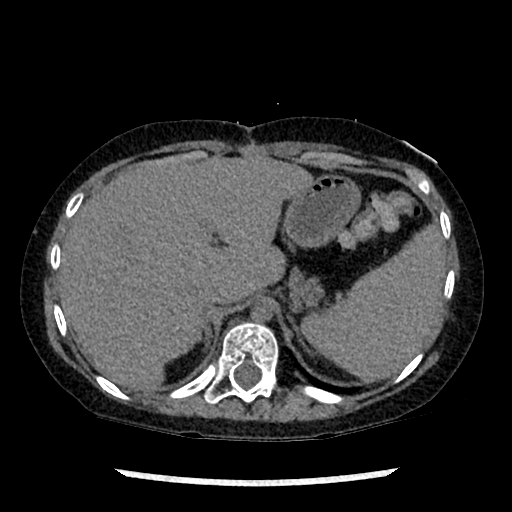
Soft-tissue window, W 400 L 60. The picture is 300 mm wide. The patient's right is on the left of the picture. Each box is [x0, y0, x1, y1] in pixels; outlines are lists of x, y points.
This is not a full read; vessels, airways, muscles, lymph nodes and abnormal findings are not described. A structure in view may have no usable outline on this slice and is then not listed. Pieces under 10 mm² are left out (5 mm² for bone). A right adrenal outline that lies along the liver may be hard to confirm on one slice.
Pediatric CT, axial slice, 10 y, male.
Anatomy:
[{"structure": "liver", "location": ["outline 238,156 288,162 312,176 302,189 280,204 271,243 283,254 283,273 277,280 246,297 204,307 197,339 165,364 164,376 158,384 134,387 113,380 86,352 63,306 60,261 74,219 97,192 127,172 155,165"]},
{"structure": "right adrenal gland", "location": ["[201, 325, 212, 353]"]},
{"structure": "spinal canal", "location": ["[234, 363, 259, 389]"]},
{"structure": "stomach", "location": ["outline 327,174 341,175 353,181 359,189 360,202 351,219 332,240 323,245 303,247 288,235 285,227 286,213 293,200 309,184"]},
{"structure": "left adrenal gland", "location": ["outline 286,315 289,315 293,318 294,323 298,327 302,339 313,353 312,356 310,356 299,344 295,331"]},
{"structure": "pancreas", "location": ["outline 293,266 296,266 301,274 305,277 316,276 319,280 320,285 326,292 317,304 313,307 307,307 304,305 299,296 288,289 289,273"]},
{"structure": "spleen", "location": ["outline 430,222 438,229 445,245 442,291 431,328 420,348 404,365 377,379 360,379 315,349 303,335 300,322 305,315 321,312 340,301 355,281 393,256"]},
{"structure": "large intestine", "location": ["outline 372,189 385,194 388,194 393,189 409,193 420,203 421,215 415,219 407,214 401,215 399,217 399,226 394,232 386,232 380,229 376,238 359,241 352,251 344,250 337,244 336,238 345,228 351,225 356,215 364,210 364,200"]},
{"structure": "skeleton", "location": ["[51, 247, 59, 266]", "[54, 307, 65, 332]", "[66, 196, 80, 215]", "[98, 378, 124, 397]", "outline 248,324 265,328 273,343 275,381 268,395 258,394 250,401 246,401 235,394 229,394 212,402 205,398 204,394 213,383 214,376 202,388 190,395 184,397 172,395 209,367 217,371 220,368 220,358 226,348 226,340 230,333 with a hole 246,352 252,355 249,362 254,365 257,362 262,371 259,382 249,390 242,389 233,380 233,368 239,361 237,358 242,357", "outline 308,387 317,388 333,394 337,396 339,400 333,403 321,401 309,395 306,392 306,389", "[399, 356, 420, 379]", "[420, 182, 427, 191]", "[440, 214, 449, 235]", "[445, 273, 453, 295]"]},
{"structure": "outer skin contour", "location": ["outline 298,116 354,120 399,138 431,157 461,197 481,252 483,304 473,340 454,373 429,402 394,421 352,433 296,441 234,441 165,433 110,421 88,411 47,370 28,337 22,319 20,279 24,255 34,226 53,193 96,149 138,126 190,119 253,125"]}]